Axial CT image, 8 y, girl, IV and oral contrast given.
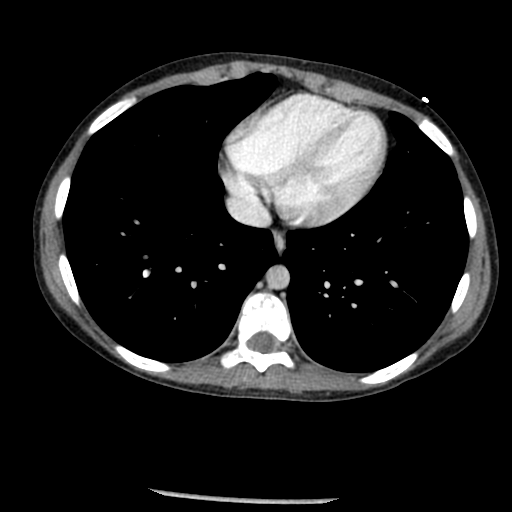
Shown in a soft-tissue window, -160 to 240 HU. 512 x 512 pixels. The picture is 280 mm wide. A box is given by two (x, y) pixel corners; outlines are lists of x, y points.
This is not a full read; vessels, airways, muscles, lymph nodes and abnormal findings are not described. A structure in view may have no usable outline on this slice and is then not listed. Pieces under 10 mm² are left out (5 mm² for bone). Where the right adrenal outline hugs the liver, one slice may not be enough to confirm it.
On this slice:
- Vertebral canal: outline (259, 333) (265, 333) (269, 335) (271, 338) (271, 347) (266, 352) (259, 352) (251, 347) (252, 338)
- Right lung: outline (257, 72) (272, 74) (275, 86) (226, 133) (217, 151) (215, 174) (223, 185) (223, 206) (227, 213) (244, 226) (268, 230) (277, 260) (244, 297) (229, 332) (214, 349) (185, 361) (162, 361) (141, 355) (119, 343) (97, 323) (78, 290) (64, 237) (64, 209) (76, 165) (94, 134) (150, 96) (177, 86) (213, 86) (240, 80) with a hole (145, 267) (151, 267) (152, 272) (147, 278) (142, 278) (141, 271)
- Left lung: outline (393, 112) (410, 120) (451, 161) (461, 189) (467, 254) (447, 309) (432, 333) (417, 348) (378, 369) (343, 371) (312, 358) (298, 340) (288, 306) (292, 277) (284, 262) (288, 247) (286, 238) (290, 232) (331, 224) (370, 193) (398, 144) (390, 115) with a hole (355, 277) (360, 277) (364, 283) (355, 286) (352, 282) with a hole (389, 279) (396, 280) (401, 288) (395, 290) (387, 282)
- Heart: outline (294, 89) (307, 90) (372, 111) (385, 131) (386, 156) (382, 168) (358, 201) (322, 225) (274, 229) (238, 221) (226, 207) (226, 188) (218, 173) (217, 160) (222, 144) (230, 131) (260, 105)
- Esophagus: (273, 232)-(285, 255)
- Bone: outline (67, 178) (69, 180) (67, 196) (61, 214) (57, 216) (55, 213) (56, 196) (61, 183); outline (62, 256) (67, 260) (69, 264) (71, 274) (75, 283) (77, 291) (76, 302) (69, 294) (61, 275) (59, 268) (59, 260); outline (126, 100) (133, 100) (125, 109) (112, 119) (96, 130) (92, 132) (90, 131) (91, 125) (100, 115) (117, 103); outline (119, 347) (122, 347) (143, 358) (159, 362) (167, 368) (163, 371) (152, 371) (135, 366) (130, 363) (118, 351); outline (257, 294) (263, 294) (264, 299) (269, 295) (274, 296) (281, 302) (285, 309) (290, 331) (284, 340) (280, 340) (267, 329) (260, 329) (243, 344) (249, 350) (261, 354) (285, 352) (292, 364) (287, 366) (283, 363) (272, 363) (263, 371) (259, 371) (248, 361) (240, 361) (226, 367) (222, 363) (222, 358) (236, 350) (240, 345) (238, 337) (240, 334) (239, 325) (244, 314) (244, 306) (249, 298); outline (411, 355) (415, 356) (414, 360) (397, 375) (385, 381) (377, 383) (366, 383) (362, 380) (373, 375) (379, 370) (386, 368); outline (424, 120) (435, 126) (446, 138) (451, 146) (451, 153) (446, 152) (421, 129) (420, 124); outline (465, 274) (469, 278) (468, 288) (461, 304) (454, 311) (452, 307) (453, 299) (460, 280); (464, 198)-(476, 235)
- Body surface (skin): outline (217, 52) (289, 56) (359, 70) (407, 90) (448, 125) (467, 154) (487, 198) (498, 254) (497, 288) (491, 309) (482, 328) (465, 348) (437, 367) (371, 395) (339, 401) (250, 399) (183, 391) (138, 377) (100, 356) (59, 321) (42, 295) (33, 260) (34, 207) (50, 166) (84, 118) (118, 88) (163, 64)